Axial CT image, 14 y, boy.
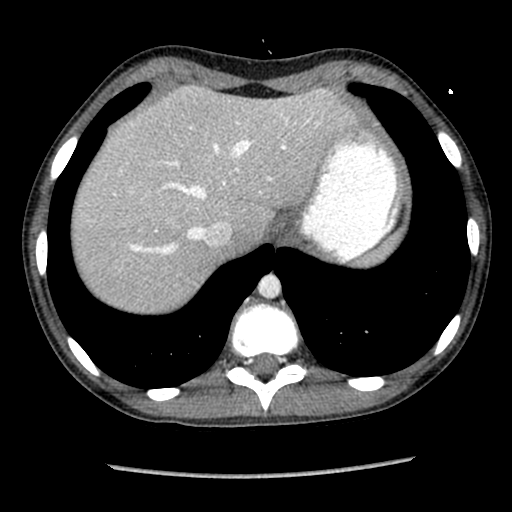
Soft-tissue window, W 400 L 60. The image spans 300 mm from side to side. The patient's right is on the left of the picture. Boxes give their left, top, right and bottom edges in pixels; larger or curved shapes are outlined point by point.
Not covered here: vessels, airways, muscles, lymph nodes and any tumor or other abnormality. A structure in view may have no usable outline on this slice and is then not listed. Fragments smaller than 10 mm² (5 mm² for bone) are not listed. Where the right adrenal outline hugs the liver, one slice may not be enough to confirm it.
Anatomy:
| Structure | Location |
|---|---|
| Right lung | outline (144, 83) (149, 87) (146, 93) (106, 126) (71, 201) (69, 251) (75, 273) (89, 295) (107, 308) (123, 314) (143, 318) (170, 316) (186, 307) (222, 266) (265, 244) (273, 248) (273, 266) (258, 279) (234, 311) (223, 345) (211, 364) (193, 377) (168, 387) (130, 385) (99, 367) (66, 328) (48, 283) (48, 219) (56, 182) (83, 133) (104, 106) (125, 90); 63.0 cm² |
| Liver | outline (191, 84) (249, 98) (280, 98) (326, 88) (352, 107) (362, 121) (340, 131) (326, 145) (303, 202) (295, 209) (278, 207) (258, 245) (222, 261) (183, 304) (160, 314) (112, 307) (90, 291) (74, 263) (70, 230) (76, 193) (116, 125) (139, 114) (170, 92); 142.8 cm² |
| Spinal canal | left=249, top=351, right=280, bottom=376 |
| Left lung | outline (355, 84) (390, 90) (404, 98) (421, 115) (457, 175) (465, 206) (465, 239) (469, 251) (463, 296) (437, 338) (408, 365) (378, 375) (352, 375) (333, 369) (313, 353) (274, 270) (274, 258) (281, 248) (288, 248) (328, 266) (368, 272) (386, 264) (410, 235) (414, 185) (406, 156) (372, 108) (368, 97) (351, 89); 86.4 cm² |
| Stomach | outline (355, 126) (370, 130) (392, 155) (401, 175) (402, 199) (399, 216) (392, 229) (363, 254) (342, 262) (325, 255) (299, 236) (294, 224) (312, 189) (328, 146) (343, 131); 34.5 cm² |
| Spleen | outline (402, 228) (405, 229) (401, 240) (393, 252) (382, 262) (367, 268) (354, 268) (350, 266) (356, 260) (372, 251) (389, 236); 2.8 cm² |
| Bones | left=36, top=232, right=47, bottom=273; outline (71, 138) (75, 138) (76, 140) (75, 147) (59, 174) (55, 177) (52, 177) (51, 169) (54, 158) (59, 149); outline (69, 339) (72, 339) (76, 342) (85, 352) (97, 370) (97, 375) (89, 371) (74, 355) (68, 343); left=148, top=388, right=178, bottom=401; outline (289, 365) (298, 365) (306, 372) (300, 380) (288, 383) (280, 387) (274, 393) (265, 409) (262, 406) (260, 399) (254, 390) (247, 386) (234, 383) (226, 375) (230, 370) (239, 367) (252, 375) (256, 380) (263, 384) (266, 384) (274, 379) (281, 369); outline (261, 304) (284, 312) (293, 323) (297, 340) (285, 353) (275, 354) (263, 351) (246, 356) (233, 344) (234, 328) (238, 318) (244, 311) (247, 312); left=349, top=377, right=383, bottom=391; outline (456, 316) (459, 317) (459, 324) (456, 332) (449, 343) (439, 353) (436, 353) (435, 351) (442, 333); outline (441, 133) (447, 135) (455, 144) (460, 155) (460, 163) (458, 166) (454, 165) (447, 157) (438, 138); left=467, top=219, right=479, bottom=254 |
| Skin surface | outline (166, 45) (192, 46) (249, 58) (282, 58) (330, 48) (367, 50) (386, 58) (405, 72) (455, 127) (473, 158) (489, 203) (489, 270) (479, 311) (466, 341) (451, 362) (419, 391) (393, 407) (350, 419) (272, 427) (188, 427) (142, 421) (117, 411) (81, 385) (61, 363) (36, 315) (24, 270) (22, 226) (30, 190) (52, 143) (100, 83) (131, 56) |